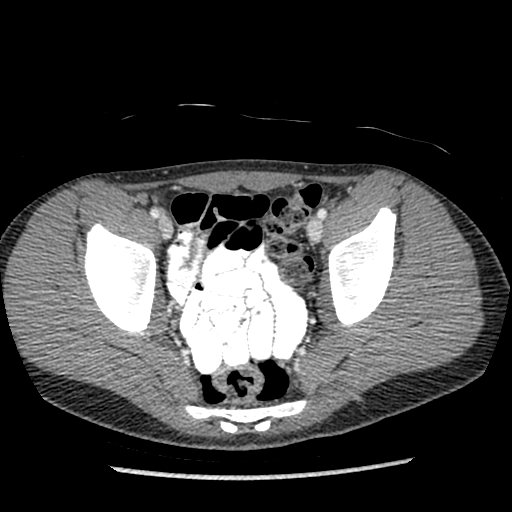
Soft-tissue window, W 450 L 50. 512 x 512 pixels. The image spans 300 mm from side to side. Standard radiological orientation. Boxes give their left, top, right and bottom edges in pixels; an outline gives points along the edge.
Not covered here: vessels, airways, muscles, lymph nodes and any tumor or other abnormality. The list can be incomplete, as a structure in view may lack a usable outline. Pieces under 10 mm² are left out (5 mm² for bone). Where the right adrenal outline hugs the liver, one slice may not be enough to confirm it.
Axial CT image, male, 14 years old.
Anatomy:
Small intestine: outline (185, 191) (264, 193) (270, 197) (260, 221) (265, 249) (279, 278) (301, 297) (307, 309) (305, 333) (288, 361) (267, 356) (242, 363) (223, 362) (208, 372) (201, 372) (194, 365) (191, 350) (179, 328) (181, 307) (168, 291) (165, 279) (167, 247) (177, 234) (169, 202) (175, 194). The large intestine is at outline (313, 181) (323, 185) (323, 200) (300, 225) (297, 237) (316, 259) (318, 273) (312, 287) (304, 289) (288, 283) (281, 276) (269, 250) (264, 219) (276, 197). The rectum is at outline (266, 359) (278, 361) (288, 369) (291, 375) (292, 386) (284, 399) (274, 403) (251, 405) (209, 405) (203, 401) (198, 384) (197, 375) (199, 373) (209, 375) (217, 372) (223, 365) (242, 366) (251, 362) (256, 364). Skeleton: outline (96, 224) (148, 248) (155, 258) (154, 297) (143, 334) (130, 334) (120, 329) (101, 311) (90, 291) (84, 260) (87, 233); outline (304, 400) (305, 405) (298, 413) (280, 417) (266, 415) (259, 419) (248, 422) (235, 421) (228, 417) (213, 414) (209, 415) (206, 418) (195, 418) (190, 415) (185, 408) (186, 406) (196, 406) (212, 410) (216, 408) (226, 410) (247, 410) (255, 408) (267, 408) (289, 402); left=220, top=421, right=237, bottom=432; left=255, top=420, right=270, bottom=431; outline (382, 207) (387, 207) (395, 214) (393, 264) (388, 285) (382, 301) (373, 311) (352, 325) (342, 325) (333, 304) (329, 255) (337, 244) (368, 226). Outer skin contour: outline (241, 158) (391, 166) (425, 182) (459, 207) (485, 236) (510, 280) (510, 297) (482, 372) (467, 385) (447, 395) (366, 427) (254, 451) (207, 451) (146, 441) (95, 425) (50, 403) (28, 372) (1, 299) (1, 231) (33, 200) (86, 174).